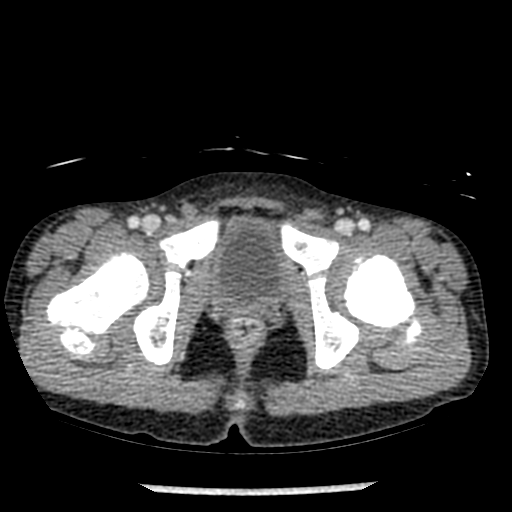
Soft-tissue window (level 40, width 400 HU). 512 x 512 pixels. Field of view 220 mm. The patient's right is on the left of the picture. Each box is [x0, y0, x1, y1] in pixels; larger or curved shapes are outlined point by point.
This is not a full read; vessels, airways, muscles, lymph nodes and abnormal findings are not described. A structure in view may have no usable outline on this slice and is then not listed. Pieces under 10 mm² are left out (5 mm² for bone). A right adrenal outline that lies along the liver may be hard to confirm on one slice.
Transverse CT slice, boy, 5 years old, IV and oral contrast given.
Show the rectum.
Outline 235,317 253,317 260,319 263,322 265,328 265,337 260,346 252,350 242,351 235,349 231,345 226,336 226,323 230,319; 2.2 cm².
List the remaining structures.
- Right proximal femur: outline 126,251 135,254 147,270 147,297 137,307 130,308 118,317 101,335 90,333 94,347 88,356 70,353 58,340 62,329 47,320 47,303 60,292 85,281 113,253; 11.2 cm²
- Urinary bladder: outline 241,215 270,220 279,247 280,303 274,311 265,315 229,311 218,303 214,292 214,267 220,243 232,218; 10.8 cm²
- Left proximal femur: outline 370,253 387,254 396,260 407,289 415,302 412,314 393,328 364,323 355,318 344,304 344,291 354,258; [405, 320, 422, 342]; 8.2 cm²
- Other bones: outline 168,271 177,272 180,275 178,279 179,304 175,319 172,355 166,363 156,364 148,360 142,353 133,326 136,318 144,310 161,303 166,289 165,274; outline 208,221 217,222 216,241 213,248 199,259 191,258 182,268 176,263 169,262 165,251 160,246 161,241 175,234 190,230; outline 285,225 289,225 298,231 311,236 323,238 329,242 336,242 338,245 338,251 328,267 308,275 304,266 292,259 284,251 281,231 282,227; outline 318,277 325,278 323,292 329,310 332,313 337,312 358,329 358,340 353,347 341,360 328,369 319,367 315,362 315,327 308,282
- Skin surface: outline 235,170 295,176 342,196 425,217 456,235 477,267 488,334 486,362 471,390 423,417 390,429 330,443 281,448 259,447 237,438 209,445 169,443 98,427 69,417 51,406 26,368 2,302 2,289 12,261 28,232 47,216 65,208 144,198 203,174